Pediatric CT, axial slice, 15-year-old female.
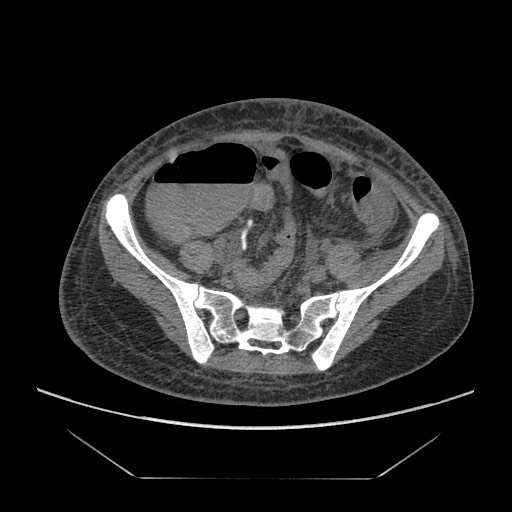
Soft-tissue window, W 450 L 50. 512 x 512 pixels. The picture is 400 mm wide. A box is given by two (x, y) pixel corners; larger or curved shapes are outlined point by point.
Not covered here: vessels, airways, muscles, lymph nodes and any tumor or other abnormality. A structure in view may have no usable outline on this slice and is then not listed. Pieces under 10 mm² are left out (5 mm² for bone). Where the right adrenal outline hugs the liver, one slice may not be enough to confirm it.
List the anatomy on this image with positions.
- Small intestine: outline (267, 147) (285, 151) (292, 192) (290, 210) (295, 225) (294, 255) (290, 265) (262, 291) (245, 295) (236, 284) (228, 260) (228, 232) (232, 228) (243, 226) (246, 216) (252, 218) (246, 241) (246, 254) (247, 259) (258, 268) (279, 245) (276, 241) (271, 241) (257, 248) (259, 234) (266, 230) (273, 236) (284, 222) (282, 207) (285, 193) (276, 179) (272, 182) (274, 203) (269, 209) (258, 210) (249, 204) (257, 183) (264, 175) (260, 154)
- Large intestine: outline (223, 141) (251, 146) (258, 154) (257, 173) (245, 208) (232, 223) (217, 233) (196, 236) (178, 245) (165, 243) (151, 231) (145, 216) (145, 194) (152, 174) (179, 154); outline (302, 149) (313, 150) (321, 153) (327, 158) (331, 165) (331, 185) (329, 191) (321, 197) (318, 197) (298, 186) (290, 175) (289, 157) (295, 150); outline (358, 173) (365, 174) (373, 179) (373, 186) (368, 198) (372, 210) (372, 218) (369, 224) (366, 224) (360, 220) (355, 215) (352, 208) (351, 184) (353, 177)
- Skeleton: outline (117, 194) (127, 202) (134, 235) (148, 259) (178, 280) (235, 296) (241, 304) (233, 311) (232, 319) (241, 331) (248, 328) (249, 308) (276, 310) (285, 328) (295, 327) (302, 320) (301, 306) (308, 299) (361, 289) (382, 278) (401, 257) (421, 216) (433, 214) (438, 224) (415, 258) (378, 285) (360, 303) (328, 367) (319, 369) (312, 355) (337, 321) (336, 314) (320, 321) (320, 335) (302, 349) (291, 347) (281, 353) (263, 353) (259, 349) (241, 349) (237, 341) (217, 340) (210, 330) (214, 315) (206, 307) (197, 307) (195, 312) (213, 347) (206, 360) (200, 362) (192, 354) (174, 295) (124, 246) (106, 218) (107, 204) with a hole (251, 337) (262, 341) (279, 340) (281, 347) (277, 350) (256, 348) (247, 341)
- Outer skin contour: outline (255, 98) (318, 102) (364, 120) (394, 140) (423, 168) (453, 207) (467, 243) (473, 288) (471, 314) (452, 345) (423, 367) (360, 393) (313, 403) (280, 407) (221, 405) (174, 397) (128, 381) (98, 365) (68, 334) (58, 299) (62, 269) (88, 203) (104, 177) (135, 146) (169, 124) (213, 106)